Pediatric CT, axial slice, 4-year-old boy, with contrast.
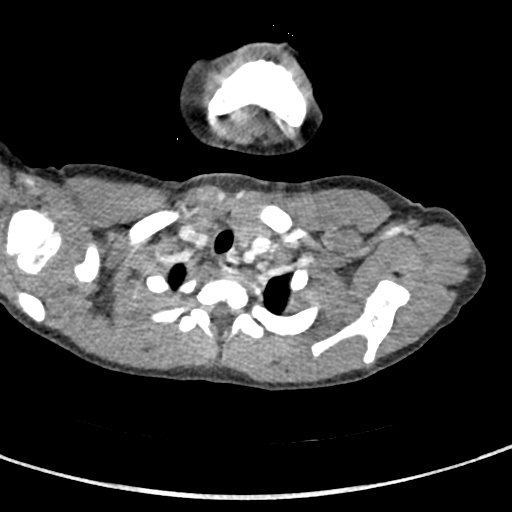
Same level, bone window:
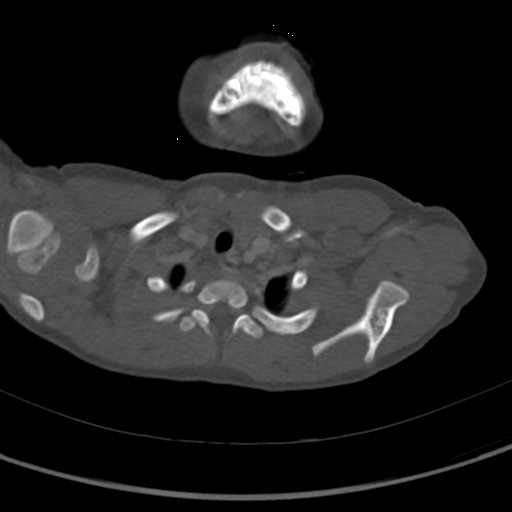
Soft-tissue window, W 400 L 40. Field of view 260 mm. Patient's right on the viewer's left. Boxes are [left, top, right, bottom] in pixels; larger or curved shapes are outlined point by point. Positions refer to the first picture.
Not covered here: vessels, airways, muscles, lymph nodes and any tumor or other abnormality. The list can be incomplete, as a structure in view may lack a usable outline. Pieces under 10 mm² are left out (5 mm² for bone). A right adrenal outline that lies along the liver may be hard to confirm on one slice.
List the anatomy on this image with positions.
Spinal canal at [211, 303, 234, 333]. Right lung: [170, 266, 183, 287]. Left lung at [265, 277, 286, 311]; about 1.4 cm² on this slice. Esophagus at [219, 251, 242, 271]; about 1.0 cm² on this slice. The skeleton is at [6, 210, 60, 273]; [19, 293, 44, 321]; [74, 246, 99, 281]; outline 160,211 176,213 177,217 172,222 154,232 144,240 136,244 131,243 130,230 133,226 144,218; [146, 275, 167, 292]; [152, 308, 184, 322]; outline 197,308 204,310 208,316 208,329 211,334 210,336 197,323 187,331 182,331 179,328 179,324 182,318 185,316 189,316 191,314 191,311; [180, 280, 195, 292]; [197, 279, 247, 309]; outline 258,60 272,62 291,72 292,80 305,101 305,113 301,123 298,126 290,126 281,118 278,122 273,111 256,103 249,103 236,110 215,115 212,124 208,105 221,87 221,80 230,76 243,64; outline 242,313 248,314 255,323 262,329 263,332 260,337 252,337 249,334 243,332 240,328 235,333 232,333 233,323 235,319; outline 257,305 276,316 284,317 292,316 312,307 316,307 317,310 313,321 303,331 295,334 282,335 267,329 257,318 252,315 252,310; [260, 206, 291, 233]; [284, 229, 305, 242]; [291, 270, 307, 290]; outline 382,280 389,280 401,286 408,292 409,297 403,305 396,309 392,325 379,343 373,359 367,363 364,361 368,340 362,334 354,334 342,338 315,356 312,352 312,346 335,335 356,321 363,314 367,299. Outer skin contour: outline 1,143 33,165 96,163 166,179 187,180 216,172 267,181 298,181 337,175 368,178 416,202 441,208 455,216 482,256 484,276 475,294 458,314 421,347 400,361 357,381 319,388 270,390 209,381 145,377 109,370 44,339 1,309; outline 255,39 274,39 289,44 301,55 311,76 321,111 320,124 312,139 291,153 260,156 212,147 196,138 182,118 180,91 191,67 205,58.